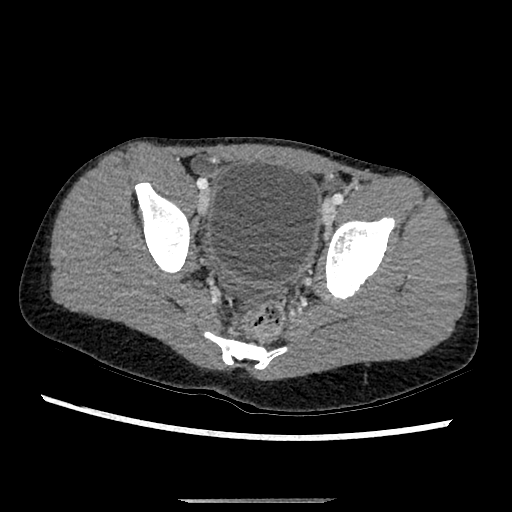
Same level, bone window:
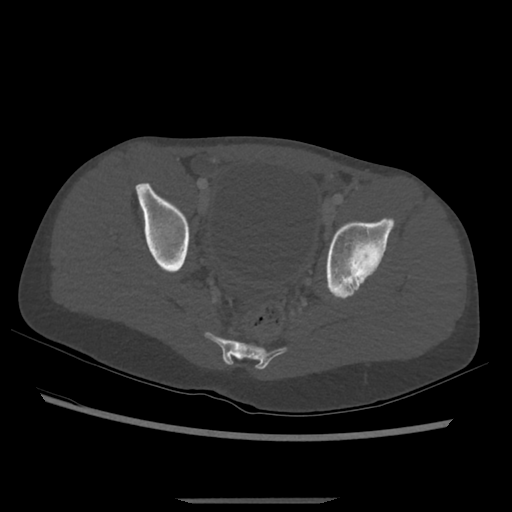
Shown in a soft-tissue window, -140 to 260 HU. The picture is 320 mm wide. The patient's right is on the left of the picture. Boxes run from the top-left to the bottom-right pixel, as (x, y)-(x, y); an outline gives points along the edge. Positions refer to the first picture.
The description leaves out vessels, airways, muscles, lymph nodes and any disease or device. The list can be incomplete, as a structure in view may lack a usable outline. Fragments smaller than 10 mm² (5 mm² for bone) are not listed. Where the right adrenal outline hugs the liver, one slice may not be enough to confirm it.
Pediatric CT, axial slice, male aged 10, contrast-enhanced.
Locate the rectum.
At (230, 296)-(286, 344).
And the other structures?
Small bowel: (191, 153)-(220, 177)
Large bowel: (320, 174)-(345, 192)
Bladder: outline (249, 159) (272, 161) (304, 172) (315, 180) (321, 194) (320, 223) (313, 252) (302, 270) (283, 283) (258, 284) (234, 280) (219, 270) (208, 250) (207, 221) (216, 179) (230, 164)
Bone: outline (143, 182) (147, 182) (159, 196) (177, 207) (186, 218) (190, 236) (188, 250) (183, 265) (175, 272) (168, 272) (156, 263) (145, 241) (143, 214) (135, 189) (137, 184); outline (206, 332) (209, 332) (215, 336) (224, 339) (235, 340) (246, 344) (262, 347) (267, 352) (271, 352) (284, 347) (286, 349) (284, 352) (273, 357) (263, 369) (258, 369) (255, 367) (259, 362) (256, 359) (246, 357) (238, 359) (233, 355) (231, 357) (233, 363) (227, 364) (222, 358) (222, 349) (214, 341) (204, 335); outline (384, 217) (392, 218) (394, 225) (377, 268) (352, 295) (345, 298) (334, 296) (326, 285) (325, 269) (327, 251) (333, 235) (345, 223) (374, 222)
Body surface (skin): outline (223, 136) (258, 136) (311, 144) (406, 172) (435, 194) (461, 224) (473, 257) (479, 334) (475, 351) (467, 364) (432, 383) (382, 401) (343, 409) (292, 413) (257, 409) (211, 391) (179, 389) (149, 381) (105, 365) (36, 332) (20, 308) (20, 280) (49, 206) (74, 173) (99, 154) (135, 138)